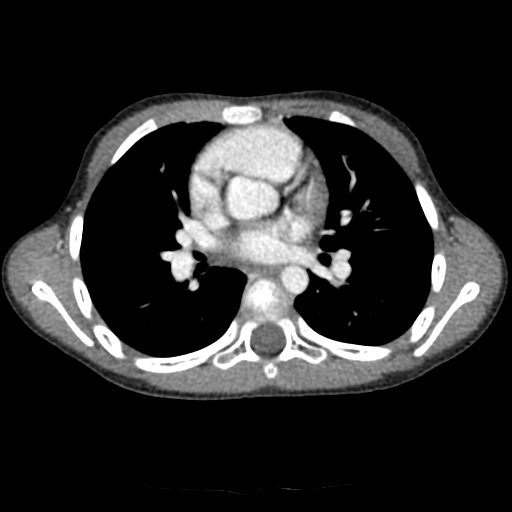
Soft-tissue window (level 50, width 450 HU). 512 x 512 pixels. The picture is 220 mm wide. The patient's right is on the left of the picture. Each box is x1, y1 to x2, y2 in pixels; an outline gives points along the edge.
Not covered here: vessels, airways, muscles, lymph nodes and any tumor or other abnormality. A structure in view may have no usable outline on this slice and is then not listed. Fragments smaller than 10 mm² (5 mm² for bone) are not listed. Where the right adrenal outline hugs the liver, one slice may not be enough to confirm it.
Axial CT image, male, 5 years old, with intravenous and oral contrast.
Anatomy:
[{"structure": "spinal canal", "location": ["x1=252 y1=326 x2=284 y2=354"]},
{"structure": "right lung", "location": ["outline [204, 122, 216, 125, 217, 129, 202, 143, 190, 162, 186, 177, 187, 209, 177, 206, 179, 224, 174, 231, 177, 245, 161, 250, 158, 255, 168, 264, 169, 273, 182, 292, 197, 291, 202, 278, 212, 268, 235, 270, 245, 280, 237, 309, 216, 339, 191, 351, 155, 355, 122, 339, 94, 303, 81, 260, 84, 221, 90, 201, 105, 175, 138, 141, 166, 126]"]},
{"structure": "left lung", "location": ["outline [300, 117, 348, 126, 376, 143, 407, 178, 429, 228, 432, 253, 425, 299, 411, 323, 386, 341, 359, 343, 331, 337, 311, 326, 296, 307, 296, 299, 311, 287, 326, 284, 339, 290, 349, 283, 353, 271, 352, 251, 346, 247, 328, 249, 323, 241, 349, 226, 366, 207, 330, 209, 331, 191, 324, 167, 314, 149, 289, 123]"]},
{"structure": "heart", "location": ["outline [260, 124, 279, 127, 297, 138, 314, 158, 325, 186, 325, 207, 317, 239, 311, 250, 294, 262, 255, 262, 211, 253, 199, 244, 193, 230, 191, 180, 198, 157, 223, 132]"]},
{"structure": "esophagus", "location": ["x1=261 y1=265 x2=280 y2=274"]},
{"structure": "bones", "location": ["outline [39, 280, 50, 287, 73, 322, 92, 341, 92, 345, 87, 345, 84, 343, 68, 325, 58, 310, 48, 301, 41, 300, 32, 291, 32, 286, 34, 282]", "x1=69 y1=216 x2=82 y2=258", "x1=73 y1=278 x2=91 y2=317", "x1=94 y1=325 x2=123 y2=357", "outline [150, 119, 153, 120, 156, 127, 142, 135, 114, 162, 112, 162, 112, 159, 121, 144, 136, 129]", "outline [234, 321, 237, 326, 234, 338, 228, 344, 211, 354, 205, 360, 192, 367, 174, 372, 152, 372, 142, 369, 136, 364, 136, 360, 139, 358, 172, 358, 201, 350, 223, 336]", "outline [247, 322, 255, 322, 256, 324, 250, 333, 249, 347, 258, 357, 258, 359, 256, 361, 249, 361, 245, 359, 240, 360, 225, 369, 222, 369, 215, 365, 213, 362, 215, 356, 227, 350, 238, 340, 240, 336, 240, 331]", "x1=222 y1=106 x2=259 y2=123", "x1=246 y1=279 x2=276 y2=319", "x1=264 y1=363 x2=276 y2=377", "outline [282, 319, 288, 319, 293, 324, 296, 335, 303, 342, 313, 348, 322, 349, 326, 354, 325, 357, 318, 363, 312, 363, 301, 357, 293, 357, 287, 360, 278, 359, 286, 346, 286, 337, 283, 328, 278, 323, 278, 321]", "outline [300, 318, 314, 332, 330, 340, 346, 344, 385, 348, 389, 351, 383, 357, 368, 361, 353, 360, 342, 357, 319, 343, 304, 336, 301, 333, 298, 324, 298, 320]", "x1=330 y1=112 x2=353 y2=124", "x1=411 y1=307 x2=434 y2=341", "outline [468, 282, 474, 282, 478, 285, 479, 291, 476, 296, 473, 299, 463, 303, 449, 317, 435, 339, 422, 354, 415, 355, 414, 352, 427, 340, 436, 325, 455, 301, 461, 289]", "x1=416 y1=185 x2=437 y2=228", "x1=432 y1=254 x2=446 y2=291"]},
{"structure": "skin surface", "location": ["outline [299, 90, 350, 94, 371, 101, 395, 115, 419, 142, 446, 195, 494, 240, 503, 253, 510, 265, 510, 288, 488, 327, 462, 352, 410, 381, 376, 391, 225, 400, 155, 397, 108, 381, 43, 339, 19, 317, 1, 293, 1, 256, 60, 205, 89, 142, 121, 110, 142, 99, 167, 93, 247, 96]"]}]